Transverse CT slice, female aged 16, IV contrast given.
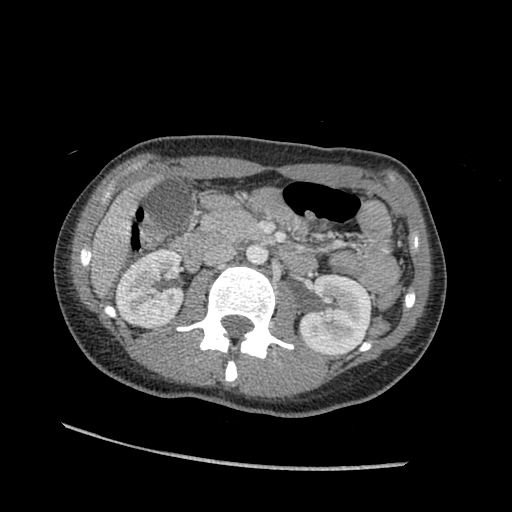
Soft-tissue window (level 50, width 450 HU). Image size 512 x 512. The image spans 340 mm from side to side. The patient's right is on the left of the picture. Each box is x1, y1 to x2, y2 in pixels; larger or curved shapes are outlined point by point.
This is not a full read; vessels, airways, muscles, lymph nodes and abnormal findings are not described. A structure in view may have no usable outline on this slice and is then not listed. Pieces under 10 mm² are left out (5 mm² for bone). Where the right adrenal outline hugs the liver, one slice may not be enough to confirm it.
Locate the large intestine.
Outline [141, 204, 143, 204, 144, 209, 151, 221, 165, 234, 165, 238, 156, 247, 135, 257, 130, 252, 131, 225, 134, 215]; outline [375, 317, 379, 317, 385, 320, 390, 325, 391, 328, 383, 335, 373, 340, 370, 340, 368, 339, 368, 335, 372, 320]; outline [398, 285, 401, 287, 401, 290, 394, 304, 383, 311, 379, 311, 376, 304, 376, 299, 380, 295].
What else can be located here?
- Spinal canal: outline [228, 314, 239, 314, 249, 319, 251, 322, 250, 329, 245, 333, 241, 334, 229, 332, 222, 324, 222, 319]
- Liver: outline [156, 174, 162, 174, 163, 177, 143, 193, 137, 204, 130, 223, 126, 260, 106, 298, 101, 300, 94, 290, 91, 278, 94, 235, 109, 207, 122, 190]
- Gallbladder: outline [173, 176, 179, 178, 183, 182, 194, 202, 193, 217, 189, 225, 179, 232, 169, 232, 165, 230, 151, 215, 146, 205, 146, 194, 149, 189, 158, 182]
- Pancreas: outline [230, 209, 241, 209, 248, 212, 256, 221, 267, 239, 231, 239, 216, 235, 206, 227, 206, 220, 211, 214, 217, 211]
- Duodenum: outline [198, 226, 202, 226, 210, 234, 221, 239, 222, 243, 212, 245, 205, 249, 201, 254, 197, 269, 195, 271, 190, 271, 186, 268, 182, 257, 174, 244, 180, 238]; outline [279, 245, 291, 246, 313, 256, 317, 260, 317, 268, 314, 271, 305, 274, 297, 274, 290, 271, 283, 264, 278, 255, 277, 248]
- Small intestine: outline [292, 181, 329, 186, 365, 200, 381, 200, 392, 226, 391, 249, 400, 270, 399, 280, 372, 293, 353, 276, 331, 267, 330, 258, 337, 252, 363, 246, 362, 233, 355, 220, 323, 233, 303, 234, 289, 231, 271, 217, 260, 217, 242, 207, 205, 210, 198, 202, 198, 196, 203, 192, 247, 196, 258, 188, 282, 186]
- Right kidney: outline [160, 249, 177, 252, 180, 265, 176, 278, 159, 280, 154, 286, 160, 293, 170, 287, 177, 287, 183, 292, 183, 299, 166, 324, 153, 328, 137, 326, 120, 315, 115, 302, 116, 286, 122, 275, 135, 262]
- Left kidney: outline [321, 275, 340, 275, 349, 278, 359, 284, 369, 296, 370, 318, 364, 337, 355, 348, 346, 353, 316, 352, 305, 343, 300, 332, 300, 320, 303, 316, 338, 306, 335, 302, 323, 300, 315, 293, 314, 282]
- Skeleton: x1=81 y1=250 x2=91 y2=265; x1=105 y1=306 x2=115 y2=316; outline [229, 267, 254, 270, 267, 278, 275, 300, 268, 330, 278, 340, 291, 344, 292, 349, 272, 342, 267, 346, 264, 358, 242, 352, 241, 343, 254, 324, 249, 318, 239, 314, 227, 314, 220, 319, 225, 330, 223, 335, 229, 341, 224, 352, 200, 348, 204, 336, 204, 330, 200, 327, 186, 331, 177, 329, 200, 322, 206, 316, 211, 287]; x1=225 y1=361 x2=237 y2=381; x1=360 y1=342 x2=370 y2=350; x1=405 y1=293 x2=414 y2=307; x1=414 y1=237 x2=417 y2=246
- Outer skin contour: outline [196, 134, 246, 136, 368, 150, 395, 158, 412, 173, 425, 196, 443, 251, 445, 299, 427, 348, 388, 389, 366, 401, 320, 415, 277, 417, 240, 411, 191, 396, 166, 398, 149, 395, 105, 374, 84, 354, 66, 324, 54, 284, 56, 242, 70, 208, 98, 173, 125, 150, 153, 138]